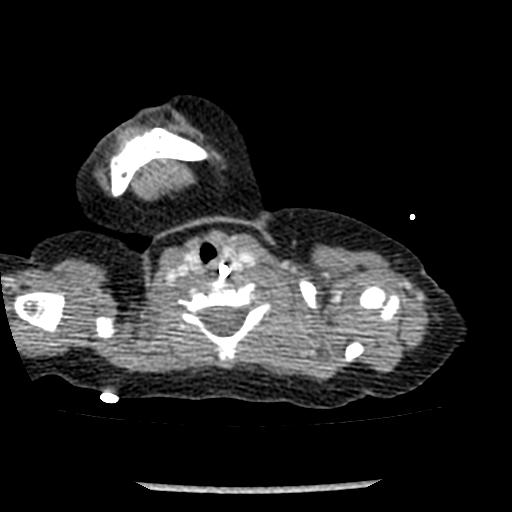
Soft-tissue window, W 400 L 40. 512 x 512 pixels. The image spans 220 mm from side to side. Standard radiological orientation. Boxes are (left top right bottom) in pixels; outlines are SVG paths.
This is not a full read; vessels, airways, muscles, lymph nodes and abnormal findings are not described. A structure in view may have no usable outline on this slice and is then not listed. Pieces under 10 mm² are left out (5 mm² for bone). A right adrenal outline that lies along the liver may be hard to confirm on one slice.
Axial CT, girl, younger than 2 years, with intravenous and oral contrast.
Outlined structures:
Vertebral canal: (197 305 247 336)
Esophagus: (213 257 235 281)
Bone: (15 292 64 331); (96 317 113 337); outline M216 281L225 284L221 288L223 290H234L236 292L239 289H242L250 284H253V289L249 293L252 297L249 299L248 303L239 306L210 305L202 307L195 311H191L188 309L186 305L183 303H179V300L190 302L193 298L192 296L197 293H201L205 296L209 295L213 290L212 284Z; outline M265 304L269 306L268 309L264 312L257 323L251 329L248 330L245 335L236 343L234 348L235 351L233 353V357L231 358L226 356L224 359H222L220 357V350L218 348L219 346L211 340L198 325L186 321L182 316L183 314H191L195 316L202 324V326L211 334L218 337H229L236 333L242 327L246 317L253 309Z; (300 281 316 307); (345 342 363 360); outline M371 287H377L384 293V299L381 303L383 306H385L388 303L391 296L397 297L398 307L389 319L385 320L381 317L382 310L384 308L383 307L381 306L376 308H366L361 305L360 298L362 294L368 288Z
Body surface (skin): outline M181 95L205 98L233 119L244 138L261 191L269 202L276 206L318 208L349 216L393 238L419 260L454 301L464 323L461 343L437 371L400 395L363 399L330 409H311L225 398L111 400L61 379L39 375L26 365L1 305L4 301L0 279L1 254L24 252L75 227L81 218L76 179L93 148L134 113Z